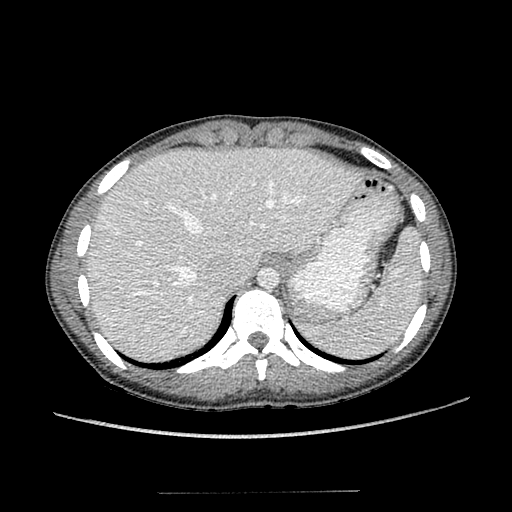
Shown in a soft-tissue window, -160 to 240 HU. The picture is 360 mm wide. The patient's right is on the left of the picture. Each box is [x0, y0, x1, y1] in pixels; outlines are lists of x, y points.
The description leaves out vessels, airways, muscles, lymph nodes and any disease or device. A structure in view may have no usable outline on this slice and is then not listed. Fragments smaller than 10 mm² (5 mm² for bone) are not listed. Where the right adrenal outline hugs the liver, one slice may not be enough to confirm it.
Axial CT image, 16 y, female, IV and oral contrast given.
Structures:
- Liver: outline 251,148 310,152 352,166 360,170 363,177 319,235 303,250 270,249 257,258 255,274 226,292 218,325 200,347 185,355 160,361 143,361 122,353 108,341 98,324 87,277 94,222 102,200 128,172 165,151 224,152
- Vertebral canal: outline 257,331 264,333 268,337 268,342 260,348 253,346 247,340 248,336 253,332
- Esophagus: outline 272,252 292,254 294,255 295,260 294,262 286,265 273,266 269,264 267,261 267,255
- Stomach: outline 371,175 386,178 393,184 401,199 402,214 379,250 375,273 365,297 353,311 336,319 307,321 298,318 289,306 282,270 296,264 314,246 355,188
- Spleen: outline 410,226 417,229 420,235 421,296 398,340 378,353 355,359 333,355 308,341 296,324 337,322 358,311 379,287 402,231
- Bone: outline 87,225 90,227 91,231 90,241 85,252 82,255 78,255 78,238 81,231; outline 81,275 85,277 88,284 89,299 86,305 84,305 81,301 77,286 78,278; outline 96,333 98,333 107,341 125,366 124,368 121,368 116,365 105,356 98,347 94,338 94,335; outline 125,160 128,161 127,169 125,172 110,188 100,193 98,191 98,187 106,174 113,167; outline 256,289 276,299 283,324 290,326 297,339 307,349 342,369 329,372 301,360 298,365 293,365 273,352 261,356 269,338 257,330 247,339 257,350 256,354 244,354 226,368 218,365 196,372 179,372 181,367 213,348 228,329 233,328 238,299 247,291; [255, 359, 267, 379]; outline 364,147 382,155 390,163 390,166 388,168 384,168 372,162 362,153 362,148; outline 423,305 425,306 426,311 421,325 407,344 397,350 396,348 403,341 405,331 413,315 418,308; outline 412,194 416,195 423,202 425,208 425,217 421,221 416,217 411,206 410,197; outline 422,242 424,242 428,247 430,255 430,267 427,271 421,265 420,245
- Body surface (skin): outline 220,114 295,116 349,128 396,156 431,189 443,209 453,237 455,286 437,334 406,373 377,389 328,405 198,411 148,401 112,385 70,341 52,311 46,292 48,253 69,204 99,169 138,140 174,124